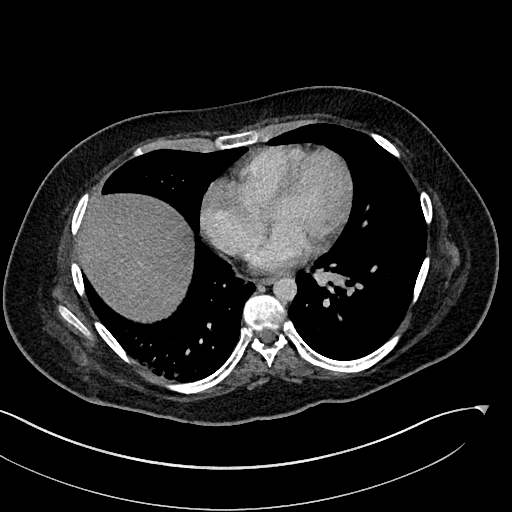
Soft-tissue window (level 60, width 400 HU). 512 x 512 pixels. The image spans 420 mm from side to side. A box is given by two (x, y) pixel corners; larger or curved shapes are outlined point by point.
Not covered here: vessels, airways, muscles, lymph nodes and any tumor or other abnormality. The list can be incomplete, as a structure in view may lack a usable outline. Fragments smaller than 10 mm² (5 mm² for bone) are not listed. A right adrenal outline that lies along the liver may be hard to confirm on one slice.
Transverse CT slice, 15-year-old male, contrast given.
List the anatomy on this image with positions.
[{"structure": "vertebral canal", "location": ["(258, 329)-(278, 343)"]},
{"structure": "right lung", "location": ["outline (243, 146) (246, 151) (208, 186) (201, 201) (197, 234) (231, 265) (239, 278) (251, 282) (255, 289) (243, 305) (239, 336) (225, 361) (201, 379) (185, 382) (168, 379) (154, 373) (126, 352) (90, 306) (85, 281) (108, 306) (130, 320) (152, 323) (166, 318) (184, 298) (192, 278) (194, 233) (172, 206) (156, 197) (130, 192) (103, 193) (102, 188) (124, 162) (153, 150) (206, 153)"], "area": "area 110.2 cm²"},
{"structure": "left lung", "location": ["outline (309, 124) (334, 124) (360, 132) (388, 152) (403, 167) (414, 186) (425, 221) (425, 252) (399, 324) (378, 347) (353, 359) (333, 359) (313, 349) (296, 330) (288, 314) (298, 293) (296, 279) (301, 274) (308, 274) (330, 294) (339, 287) (349, 297) (364, 288) (359, 281) (335, 271) (337, 264) (334, 261) (326, 268) (315, 266) (316, 261) (332, 248) (350, 218) (354, 182) (348, 162) (323, 143) (271, 143) (277, 136) with a hole (367, 203) (370, 208) (363, 214) (363, 208) with a hole (365, 218) (368, 224) (361, 228) (359, 224) with a hole (375, 263) (378, 268) (371, 274) (369, 269) with a hole (328, 296) (330, 306) (323, 308) (321, 301) with a hole (337, 311) (344, 319) (342, 322) (337, 320)"], "area": "area 123.5 cm²"},
{"structure": "heart", "location": ["outline (296, 144) (322, 146) (342, 158) (351, 181) (349, 212) (336, 238) (318, 256) (286, 271) (251, 273) (235, 257) (215, 247) (202, 234) (200, 217) (204, 196) (216, 179) (253, 148)"], "area": "area 102.3 cm²"},
{"structure": "esophagus", "location": ["(262, 276)-(273, 285)"]},
{"structure": "liver", "location": ["outline (109, 194) (140, 194) (165, 202) (184, 220) (193, 238) (193, 267) (187, 289) (169, 313) (154, 321) (137, 321) (116, 311) (99, 294) (86, 273) (78, 247) (78, 231) (91, 202) (98, 196)"], "area": "area 78.8 cm²"},
{"structure": "bone", "location": ["outline (64, 308) (69, 311) (83, 325) (85, 329) (80, 330) (65, 318) (61, 313)", "(71, 264)-(83, 294)", "outline (85, 195) (87, 195) (86, 207) (80, 224) (75, 233) (73, 233) (72, 218) (78, 203)", "outline (97, 322) (101, 324) (115, 339) (123, 350) (127, 358) (127, 361) (123, 359) (100, 335) (95, 325)", "(136, 149)-(141, 154)", "outline (262, 295) (274, 298) (282, 307) (282, 311) (276, 310) (275, 313) (271, 312) (266, 318) (267, 321) (276, 327) (265, 325) (260, 329) (253, 328) (250, 331) (251, 335) (240, 358) (229, 373) (214, 385) (192, 393) (185, 393) (172, 389) (170, 386) (188, 384) (210, 376) (227, 361) (240, 341) (242, 330) (244, 328) (248, 329) (252, 327) (244, 317) (246, 303) (251, 298)", "(216, 131)-(257, 148)", "outline (280, 334) (284, 337) (286, 343) (276, 352) (271, 361) (271, 364) (268, 365) (267, 360) (257, 350) (252, 347) (252, 343) (255, 339) (257, 339) (260, 343) (263, 344) (263, 349) (276, 348) (277, 346) (275, 343) (279, 339)", "outline (286, 322) (291, 323) (297, 334) (313, 351) (331, 360) (337, 361) (351, 361) (363, 358) (376, 351) (395, 337) (397, 337) (397, 340) (393, 347) (384, 356) (369, 367) (354, 372) (335, 371) (315, 365) (305, 359) (300, 354) (290, 337) (285, 333) (283, 326)", "outline (373, 134) (387, 140) (395, 148) (398, 154) (395, 155) (383, 147) (373, 137)", "outline (426, 258) (429, 261) (427, 273) (417, 298) (414, 300) (414, 289) (416, 285) (416, 280) (422, 267) (422, 264)", "(421, 193)-(431, 221)"]},
{"structure": "body surface (skin)", "location": ["outline (308, 86) (357, 88) (401, 105) (435, 135) (474, 186) (495, 229) (499, 265) (491, 302) (471, 338) (448, 357) (357, 399) (320, 403) (284, 417) (234, 425) (198, 425) (99, 405) (71, 393) (40, 372) (24, 356) (10, 334) (1, 310) (1, 286) (26, 212) (53, 166) (87, 137) (127, 118) (169, 110) (212, 108)"]}]